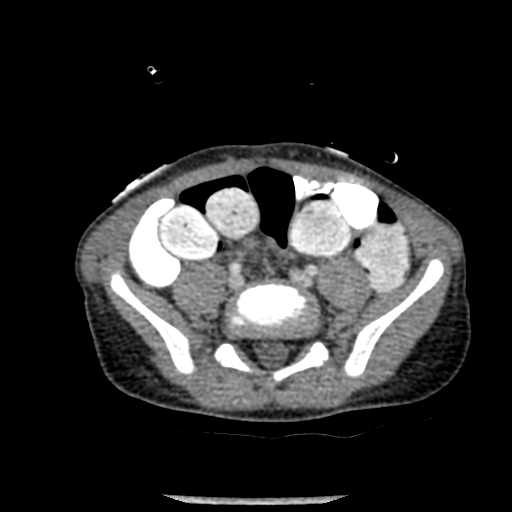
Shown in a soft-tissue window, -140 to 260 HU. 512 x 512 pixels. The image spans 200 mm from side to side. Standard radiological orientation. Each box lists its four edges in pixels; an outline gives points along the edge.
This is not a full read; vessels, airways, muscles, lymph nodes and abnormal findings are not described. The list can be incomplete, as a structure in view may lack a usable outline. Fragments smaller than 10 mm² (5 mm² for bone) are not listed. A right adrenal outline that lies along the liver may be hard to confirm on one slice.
Axial CT image, boy, 3 years old, with intravenous and oral contrast.
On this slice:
[{"structure": "small intestine", "location": ["outline (294, 175) (302, 175) (329, 182) (348, 182) (369, 188) (377, 196) (376, 211) (373, 220) (363, 227) (354, 227) (344, 217) (334, 198) (326, 191) (315, 191) (297, 198)"]},
{"structure": "large intestine", "location": ["outline (261, 163) (276, 166) (292, 175) (297, 200) (317, 192) (328, 194) (343, 218) (356, 229) (365, 228) (374, 221) (378, 196) (384, 198) (400, 217) (411, 242) (412, 261) (407, 280) (391, 291) (379, 293) (349, 250) (327, 258) (305, 257) (291, 261) (270, 251) (231, 243) (226, 243) (223, 250) (212, 257) (191, 260) (178, 255) (180, 271) (169, 285) (149, 287) (137, 277) (128, 260) (128, 242) (138, 220) (154, 201) (169, 195) (175, 196) (177, 201) (179, 191) (186, 186) (242, 172)"]},
{"structure": "bones", "location": ["outline (116, 273) (121, 277) (128, 289) (149, 310) (177, 329) (187, 339) (188, 353) (193, 365) (193, 369) (189, 373) (181, 372) (176, 367) (163, 337) (152, 323) (113, 290) (111, 286) (111, 279)", "left=215, top=344, right=249, bottom=371", "left=237, top=284, right=305, bottom=325", "outline (316, 342) (321, 343) (326, 349) (327, 359) (324, 360) (318, 366) (307, 367) (302, 370) (291, 373) (279, 380) (276, 380) (274, 378) (275, 372) (287, 368) (303, 359) (310, 351) (310, 348)", "outline (435, 259) (441, 263) (443, 268) (442, 274) (438, 280) (394, 318) (379, 335) (373, 345) (363, 371) (356, 376) (349, 375) (345, 370) (345, 365) (354, 349) (358, 334) (367, 325) (399, 305) (416, 288) (424, 276) (429, 263)"]},
{"structure": "skin surface", "location": ["outline (273, 142) (308, 143) (339, 150) (429, 204) (457, 231) (466, 263) (470, 341) (460, 369) (435, 394) (406, 405) (349, 412) (310, 422) (244, 423) (146, 403) (121, 391) (103, 372) (92, 344) (75, 270) (78, 244) (88, 226) (124, 187) (158, 166) (209, 147)"]}]